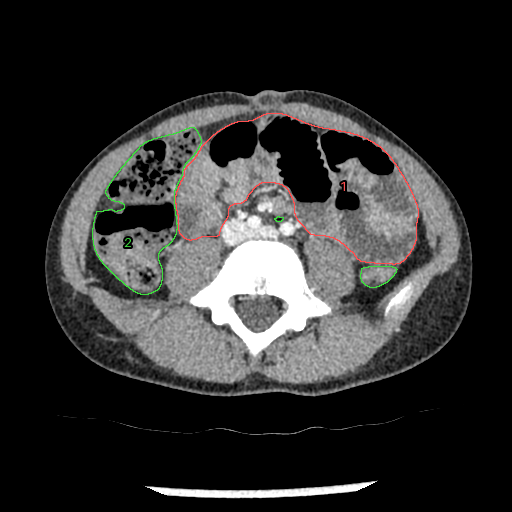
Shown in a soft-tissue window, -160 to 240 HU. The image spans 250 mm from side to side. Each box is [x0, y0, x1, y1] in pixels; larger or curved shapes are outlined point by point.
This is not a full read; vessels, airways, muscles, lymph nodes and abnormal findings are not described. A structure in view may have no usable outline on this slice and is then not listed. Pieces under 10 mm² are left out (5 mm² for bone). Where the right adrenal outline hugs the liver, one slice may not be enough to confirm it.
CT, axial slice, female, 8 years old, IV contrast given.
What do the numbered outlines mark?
1: small bowel
2: large bowel
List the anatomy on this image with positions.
- Small bowel: outline 266,113 282,113 315,126 357,134 380,146 391,157 418,208 416,240 403,261 395,264 360,261 338,240 310,234 297,220 288,190 274,182 260,183 246,200 231,205 219,235 189,240 179,233 175,195 186,166 220,129
- Large bowel: outline 189,127 197,130 201,143 185,164 174,191 176,234 158,254 162,268 159,288 140,294 119,280 96,254 92,239 94,217 96,211 116,211 124,207 122,203 108,198 105,190 140,145; [274, 216, 283, 221]; [360, 266, 397, 287]
- Bone: outline 270,241 293,250 301,264 307,287 330,310 307,317 302,329 286,329 253,354 227,322 214,323 208,306 194,305 190,300 214,280 237,248 249,242 with a hole 238,293 276,295 286,301 288,309 268,329 254,333 241,322 228,303 229,297; [386, 285, 410, 312]
- Body surface (skin): outline 279,90 319,92 358,108 415,151 447,186 463,214 472,255 469,301 455,333 435,354 406,371 323,395 199,394 126,377 90,360 62,330 46,285 46,246 50,227 72,183 106,146 168,106 207,93 248,94